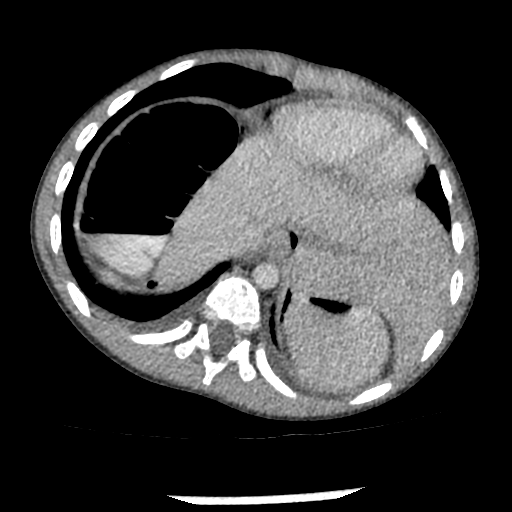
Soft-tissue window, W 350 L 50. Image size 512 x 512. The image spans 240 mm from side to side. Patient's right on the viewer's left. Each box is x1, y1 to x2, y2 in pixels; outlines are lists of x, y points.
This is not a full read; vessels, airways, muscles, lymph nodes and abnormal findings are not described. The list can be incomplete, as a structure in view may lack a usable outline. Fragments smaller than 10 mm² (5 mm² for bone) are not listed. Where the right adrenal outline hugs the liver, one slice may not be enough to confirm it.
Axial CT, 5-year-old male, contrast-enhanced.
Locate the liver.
Outline [261, 133, 268, 133, 297, 166, 329, 190, 362, 202, 379, 202, 401, 194, 409, 195, 434, 217, 443, 230, 452, 255, 447, 297, 423, 349, 402, 370, 393, 370, 394, 335, 386, 317, 376, 306, 294, 288, 294, 261, 305, 238, 303, 230, 295, 224, 284, 223, 275, 227, 256, 245, 216, 261, 189, 281, 164, 284, 155, 276, 168, 240, 188, 207, 235, 152, 249, 138].
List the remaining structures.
- Large bowel: outline [179, 99, 203, 99, 222, 104, 247, 120, 253, 130, 191, 198, 149, 269, 137, 277, 126, 277, 119, 288, 112, 287, 98, 277, 96, 269, 100, 260, 86, 247, 78, 232, 78, 209, 88, 170, 105, 141, 127, 119, 150, 106]
- Vertebral canal: x1=209 y1=322 x2=238 y2=351
- Heart: outline [312, 97, 359, 102, 400, 123, 416, 139, 422, 151, 423, 168, 418, 180, 397, 194, 365, 200, 332, 189, 307, 173, 280, 146, 270, 128, 268, 115, 283, 102]
- Esophagus: x1=269 y1=242 x2=291 y2=259
- Spleen: outline [295, 294, 302, 296, 314, 308, 335, 316, 349, 314, 358, 306, 376, 310, 389, 335, 388, 355, 382, 367, 363, 383, 345, 391, 322, 391, 304, 383, 292, 362, 286, 334, 286, 316]
- Left lung: outline [430, 167, 433, 167, 437, 173, 437, 177, 439, 179, 439, 183, 441, 186, 441, 191, 447, 202, 447, 209, 449, 211, 449, 224, 447, 227, 440, 220, 440, 218, 431, 207, 417, 195, 417, 188, 426, 176, 426, 173]
- Bone: x1=49 y1=215 x2=60 y2=252; x1=55 y1=162 x2=73 y2=194; x1=67 y1=282 x2=89 y2=316; x1=75 y1=123 x2=97 y2=149; x1=108 y1=90 x2=134 y2=115; outline [185, 321, 191, 324, 188, 331, 181, 337, 171, 341, 167, 341, 161, 344, 142, 344, 135, 342, 131, 338, 132, 336, 139, 334, 162, 333, 169, 331, 180, 326]; x1=161 y1=60 x2=193 y2=79; outline [202, 324, 205, 324, 207, 328, 209, 342, 208, 348, 204, 349, 196, 345, 191, 352, 185, 357, 178, 357, 175, 352, 175, 348, 180, 344, 188, 342, 192, 339, 198, 332, 198, 329]; x1=203 y1=357 x2=224 y2=384; x1=206 y1=277 x2=259 y2=324; outline [244, 340, 247, 340, 249, 342, 247, 360, 255, 372, 254, 376, 249, 380, 244, 380, 240, 375, 238, 361, 236, 359, 232, 360, 228, 358, 228, 354, 230, 351]; outline [260, 349, 263, 350, 266, 361, 273, 373, 291, 390, 295, 395, 294, 397, 285, 395, 279, 391, 264, 377, 257, 365, 256, 359, 256, 352]; x1=351 y1=383 x2=391 y2=404; x1=406 y1=117 x2=426 y2=147; x1=421 y1=329 x2=443 y2=360; x1=440 y1=170 x2=452 y2=201; x1=450 y1=271 x2=463 y2=303; x1=452 y1=223 x2=464 y2=252
- Body surface (skin): outline [221, 48, 275, 50, 366, 76, 411, 103, 434, 128, 454, 164, 477, 233, 479, 270, 475, 295, 463, 324, 438, 361, 415, 384, 381, 405, 332, 420, 281, 421, 251, 415, 200, 395, 149, 381, 110, 359, 80, 333, 57, 303, 38, 268, 30, 233, 33, 201, 46, 165, 68, 130, 98, 100, 136, 74, 174, 56]